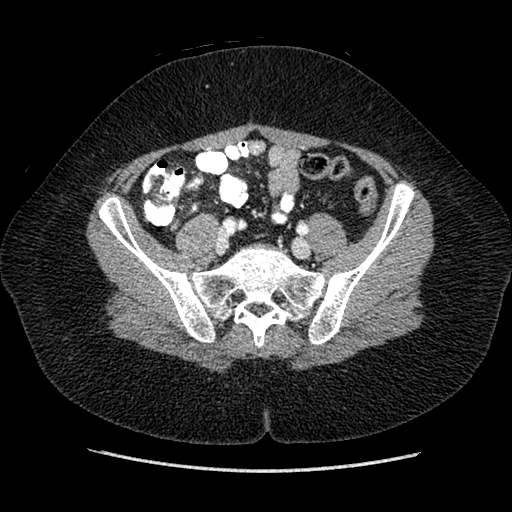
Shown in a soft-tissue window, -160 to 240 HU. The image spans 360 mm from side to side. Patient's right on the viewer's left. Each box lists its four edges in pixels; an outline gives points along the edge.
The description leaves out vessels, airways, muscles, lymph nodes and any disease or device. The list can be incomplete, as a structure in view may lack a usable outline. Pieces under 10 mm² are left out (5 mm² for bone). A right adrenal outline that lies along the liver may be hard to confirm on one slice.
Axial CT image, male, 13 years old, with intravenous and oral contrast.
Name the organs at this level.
Large bowel and small bowel.
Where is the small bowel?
Outline (253, 139) (259, 139) (265, 142) (264, 151) (259, 155) (250, 154) (247, 157) (240, 156) (236, 160) (228, 157) (227, 166) (223, 172) (241, 178) (247, 183) (248, 197) (239, 207) (235, 207) (220, 199) (220, 176) (214, 173) (203, 171) (202, 185) (196, 190) (184, 190) (191, 177) (198, 172) (195, 157) (199, 152) (222, 152) (228, 145) (235, 145) (240, 141); left=236, top=218, right=247, bottom=230; left=267, top=145, right=300, bottom=224.
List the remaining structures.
- Large bowel: left=141, top=158, right=185, bottom=226; left=183, top=202, right=198, bottom=218; left=296, top=153, right=351, bottom=180; left=354, top=175, right=377, bottom=216
- Bone: outline (110, 198) (119, 200) (129, 230) (145, 255) (161, 268) (186, 275) (192, 291) (211, 323) (212, 340) (200, 340) (189, 333) (167, 288) (117, 238) (100, 217) (101, 207); outline (248, 249) (280, 252) (299, 268) (313, 272) (317, 276) (322, 275) (324, 279) (321, 293) (311, 305) (307, 303) (314, 290) (312, 286) (316, 278) (313, 275) (290, 274) (277, 283) (269, 298) (290, 315) (282, 324) (270, 324) (265, 329) (263, 343) (259, 346) (254, 341) (252, 330) (245, 323) (236, 323) (234, 320) (235, 309) (248, 297) (242, 288) (234, 289) (239, 285) (236, 279) (225, 274) (201, 276) (200, 293) (208, 299) (211, 306) (202, 299) (192, 279) (195, 272) (214, 270) (241, 251) with a hole (251, 301) (264, 301) (273, 309) (258, 318) (244, 308); left=291, top=300, right=303, bottom=309; outline (399, 184) (409, 187) (413, 192) (400, 226) (350, 292) (338, 330) (325, 341) (313, 343) (309, 335) (312, 330) (311, 326) (324, 299) (330, 278) (334, 274) (355, 269) (372, 252) (382, 236) (394, 190)
- Body surface (skin): outline (250, 44) (308, 48) (352, 64) (396, 98) (491, 193) (510, 220) (510, 284) (503, 296) (483, 361) (450, 398) (388, 431) (334, 443) (282, 443) (265, 437) (243, 446) (204, 446) (166, 441) (124, 429) (77, 406) (46, 378) (34, 357) (14, 305) (1, 284) (1, 236) (59, 159) (116, 97) (152, 70) (172, 60) (217, 48)